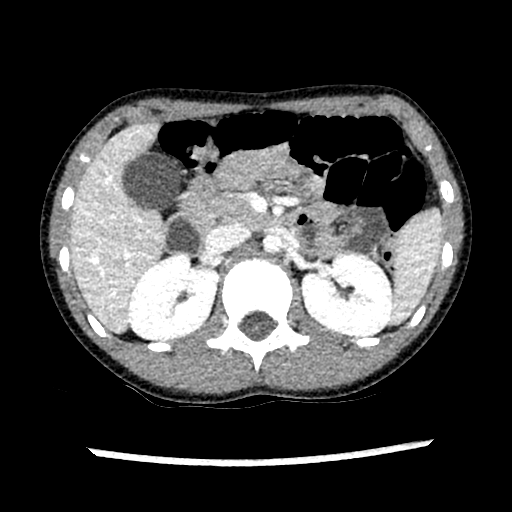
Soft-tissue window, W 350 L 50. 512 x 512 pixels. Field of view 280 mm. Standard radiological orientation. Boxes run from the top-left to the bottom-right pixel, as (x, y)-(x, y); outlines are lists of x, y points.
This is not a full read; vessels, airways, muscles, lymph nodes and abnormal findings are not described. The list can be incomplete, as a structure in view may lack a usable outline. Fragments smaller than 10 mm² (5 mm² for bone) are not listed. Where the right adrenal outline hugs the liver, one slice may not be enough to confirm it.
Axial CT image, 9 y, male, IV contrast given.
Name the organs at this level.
Vertebral canal, liver, gallbladder, spleen, pancreas, duodenum, small bowel, large bowel, right kidney and left kidney.
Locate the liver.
Outline (144, 122) (155, 123) (155, 133) (145, 148) (122, 164) (117, 182) (129, 202) (160, 218) (162, 250) (134, 282) (127, 299) (126, 328) (121, 333) (114, 333) (93, 313) (74, 274) (70, 251) (72, 208) (80, 182) (103, 146) (124, 128).
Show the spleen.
Outline (433, 208) (438, 209) (443, 226) (442, 246) (437, 264) (425, 292) (408, 318) (399, 325) (388, 325) (392, 314) (398, 236) (412, 218).
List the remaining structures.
Vertebral canal: (238, 309)-(277, 341)
Gallbladder: outline (146, 152) (170, 159) (179, 169) (179, 189) (175, 199) (168, 206) (156, 209) (144, 207) (129, 199) (120, 187) (119, 177) (124, 164) (131, 157)
Pancreas: (192, 187)-(266, 228)
Duodenum: (164, 211)-(206, 257)
Small bowel: outline (308, 113) (389, 115) (401, 124) (411, 140) (413, 152) (391, 180) (382, 201) (386, 233) (379, 247) (378, 263) (368, 255) (350, 250) (337, 251) (322, 262) (305, 258) (301, 253) (300, 238) (286, 218) (302, 201) (296, 195) (269, 197) (244, 187) (219, 185) (198, 197) (188, 210) (178, 205) (182, 190) (192, 176) (212, 175) (233, 153) (266, 150) (286, 144) (294, 136) (300, 118)
Large bowel: outline (265, 109) (288, 110) (298, 116) (291, 137) (284, 143) (262, 149) (234, 151) (209, 174) (187, 170) (157, 143) (160, 126) (171, 120) (212, 119); outline (409, 160) (415, 160) (427, 171) (428, 194) (424, 206) (412, 215) (396, 234) (392, 277) (380, 258) (380, 250) (389, 230) (383, 205) (392, 182)
Right kidney: outline (179, 253) (189, 256) (192, 268) (210, 268) (218, 275) (209, 314) (200, 327) (189, 333) (158, 340) (143, 337) (132, 328) (128, 318) (132, 291) (151, 267)
Left kidney: outline (342, 252) (359, 254) (370, 259) (388, 280) (389, 318) (373, 335) (358, 337) (336, 331) (312, 316) (304, 303) (302, 280) (309, 273) (327, 280) (336, 295) (343, 300) (353, 294) (356, 286) (330, 269) (333, 258)
Bone: (59, 247)-(70, 270); (61, 187)-(74, 209); (80, 155)-(89, 161); (88, 315)-(106, 336); (148, 341)-(169, 351); outline (254, 259) (265, 260) (285, 273) (292, 289) (286, 314) (287, 324) (295, 333) (309, 337) (307, 343) (298, 345) (293, 350) (284, 344) (267, 351) (257, 369) (248, 353) (231, 346) (223, 350) (207, 344) (209, 339) (220, 336) (229, 323) (222, 300) (224, 279) (236, 264) with a hole (254, 309) (264, 310) (278, 322) (277, 327) (265, 339) (257, 342) (246, 337) (236, 325) (245, 313); (356, 337)-(379, 346); (410, 306)-(425, 326); (440, 180)-(453, 202); (441, 242)-(452, 266)
Body surface (skin): outline (330, 84) (379, 85) (405, 94) (436, 125) (458, 162) (471, 208) (471, 245) (461, 285) (441, 323) (425, 344) (393, 373) (371, 387) (341, 397) (294, 401) (259, 396) (195, 406) (166, 401) (132, 388) (100, 363) (75, 337) (62, 318) (46, 281) (40, 252) (40, 221) (50, 180) (64, 152) (104, 107) (139, 90) (193, 88) (273, 92)